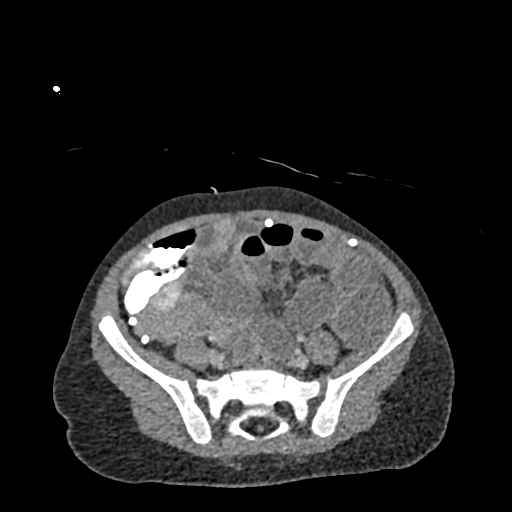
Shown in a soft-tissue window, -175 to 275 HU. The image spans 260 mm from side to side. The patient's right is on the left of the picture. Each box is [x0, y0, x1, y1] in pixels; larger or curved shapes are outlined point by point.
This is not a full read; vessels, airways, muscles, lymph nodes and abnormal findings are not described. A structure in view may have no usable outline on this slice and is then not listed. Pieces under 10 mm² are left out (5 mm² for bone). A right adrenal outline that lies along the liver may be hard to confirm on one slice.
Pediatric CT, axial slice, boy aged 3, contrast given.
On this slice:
Small intestine: outline 255,218 286,220 356,239 375,260 386,284 367,283 346,294 324,268 304,266 298,262 289,272 283,288 267,294 259,314 246,323 229,347 205,338 184,339 172,345 142,342 128,322 120,284 121,273 129,261 149,242 176,230 218,219. The large intestine is at outline 315,274 331,276 346,296 367,285 384,286 393,302 394,313 383,335 363,349 348,349 334,330 323,323 306,334 295,335 293,354 284,367 236,367 231,361 230,349 242,336 248,322 258,316 280,317 297,283. The bones are at outline 108,315 115,322 128,345 141,359 163,374 187,382 193,395 193,401 209,426 211,437 206,443 198,443 191,436 172,397 155,380 132,365 110,344 99,328 102,318; outline 245,370 272,370 284,376 291,376 300,382 316,381 319,389 315,395 305,401 306,413 301,420 296,416 294,406 284,399 266,405 264,403 245,404 238,398 230,398 221,407 218,417 215,417 210,411 208,397 198,391 197,381 212,382 226,374; outline 258,409 262,411 264,410 266,412 260,415 249,414 244,419 242,419 238,424 240,429 252,436 254,438 253,439 248,439 242,435 234,434 229,430 230,425 234,420 250,410; [267, 422, 288, 437]; outline 402,313 407,314 410,319 413,327 410,334 358,376 349,387 341,403 333,431 323,437 315,433 312,429 312,423 318,408 325,399 328,380 333,380 346,374 371,357 384,343. Skin surface: outline 260,186 293,188 325,201 375,234 413,272 439,320 453,362 453,394 443,436 428,454 405,467 267,486 132,483 96,473 72,451 53,395 55,371 90,278 125,231 158,204 190,193.